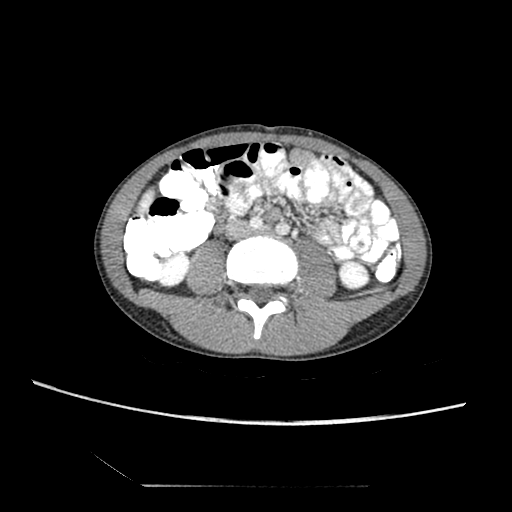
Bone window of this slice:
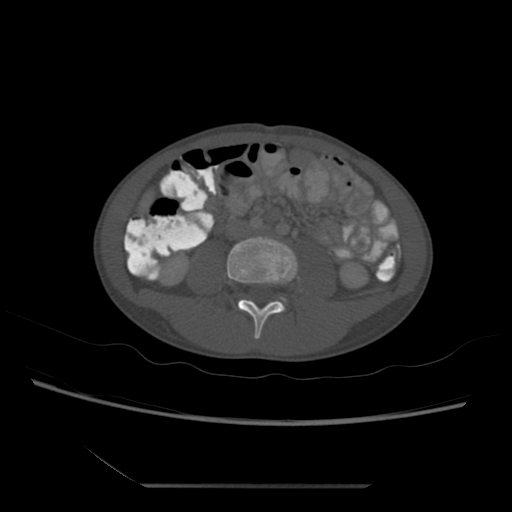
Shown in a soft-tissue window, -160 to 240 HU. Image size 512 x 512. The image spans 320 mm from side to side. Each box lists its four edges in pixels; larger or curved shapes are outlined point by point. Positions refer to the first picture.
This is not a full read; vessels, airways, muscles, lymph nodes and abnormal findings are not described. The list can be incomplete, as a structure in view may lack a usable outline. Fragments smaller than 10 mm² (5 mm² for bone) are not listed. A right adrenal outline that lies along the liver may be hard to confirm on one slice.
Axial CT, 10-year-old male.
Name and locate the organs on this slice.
| Organ or tissue | Where |
|---|---|
| Liver | left=137, top=187, right=154, bottom=212 |
| Small intestine | outline (261, 141) (279, 142) (288, 152) (298, 146) (344, 159) (389, 208) (397, 222) (399, 236) (389, 242) (369, 265) (354, 259) (338, 262) (307, 233) (321, 220) (343, 224) (347, 220) (346, 210) (334, 202) (312, 204) (283, 195) (257, 199) (244, 215) (233, 216) (222, 233) (216, 235) (216, 216) (206, 204) (220, 192) (219, 169) (224, 164) (242, 159) (252, 144); left=263, top=206, right=282, bottom=224 |
| Large intestine | outline (241, 142) (249, 142) (246, 152) (217, 168) (217, 193) (210, 195) (205, 203) (214, 218) (211, 234) (192, 250) (167, 258) (152, 280) (131, 273) (126, 266) (124, 232) (131, 216) (143, 215) (148, 209) (162, 176) (168, 170) (167, 164) (189, 149); left=373, top=240, right=401, bottom=284 |
| Right kidney | left=158, top=255, right=189, bottom=285 |
| Left kidney | left=338, top=262, right=369, bottom=288 |
| Bones | outline (256, 236) (266, 236) (282, 242) (293, 252) (297, 262) (297, 270) (289, 281) (283, 283) (244, 283) (228, 277) (226, 263) (230, 250) (240, 241); outline (240, 299) (251, 300) (260, 309) (269, 302) (277, 300) (284, 305) (285, 309) (279, 313) (270, 314) (267, 317) (262, 326) (260, 336) (256, 339) (253, 336) (254, 319) (247, 312) (238, 308) (237, 303); left=280, top=297, right=285, bottom=301 |
| Skin surface | outline (234, 124) (297, 126) (321, 132) (373, 160) (409, 194) (429, 233) (431, 268) (419, 299) (391, 330) (366, 345) (320, 359) (281, 361) (257, 357) (213, 357) (186, 351) (159, 339) (133, 321) (113, 301) (104, 287) (94, 254) (96, 227) (108, 198) (136, 167) (157, 152) (205, 130) |